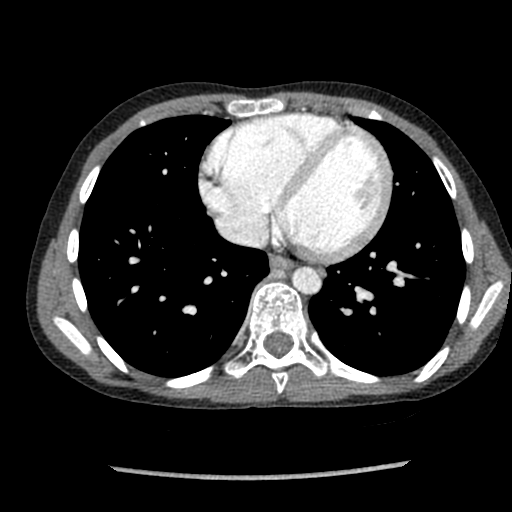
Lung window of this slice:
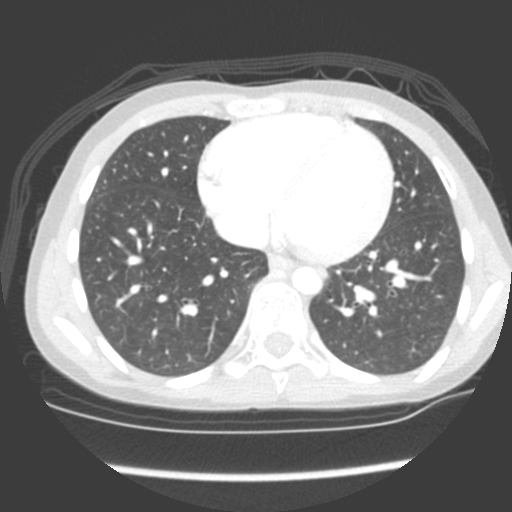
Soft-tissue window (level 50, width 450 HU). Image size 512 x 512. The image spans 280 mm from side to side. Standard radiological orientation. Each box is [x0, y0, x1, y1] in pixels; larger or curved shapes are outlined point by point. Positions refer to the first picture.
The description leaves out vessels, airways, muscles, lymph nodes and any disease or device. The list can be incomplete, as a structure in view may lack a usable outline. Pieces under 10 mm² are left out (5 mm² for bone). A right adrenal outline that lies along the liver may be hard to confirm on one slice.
Axial CT, male aged 12, IV and oral contrast given.
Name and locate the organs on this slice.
Right lung: outline 180,116 209,116 228,121 228,125 205,146 199,158 197,192 217,234 236,246 263,252 268,271 253,286 241,324 219,357 196,371 165,376 132,365 103,335 88,307 78,255 84,210 107,160 136,130 with a hole 130,255 137,255 141,261 130,265 127,262 with a hole 207,275 211,275 213,281 206,286 202,281 with a hole 187,303 198,308 194,316 181,312; 95.6 cm²
Heart: outline 304,112 345,120 363,128 379,142 389,163 390,196 381,225 361,248 335,262 299,258 262,247 237,235 212,214 199,188 199,170 204,153 223,131 256,117; 68.0 cm²
Spinal canal: outline 276,332 281,332 288,335 291,340 291,345 288,351 280,355 271,353 266,346 267,338 271,334
Esophagus: [270, 255, 289, 268]
Left lung: outline 360,118 392,126 429,159 449,197 459,230 465,273 455,314 437,350 424,363 403,373 371,373 344,362 324,344 310,318 310,302 324,286 329,268 352,258 374,239 388,215 394,188 400,184 394,180 392,163 383,144 357,122 with a hole 390,259 395,259 403,271 422,278 407,279 403,288 393,286 393,275 381,269 with a hole 354,285 361,285 375,294 373,303 378,309 375,316 367,312 368,302 359,304 355,301 with a hole 342,305 352,307 353,314 343,315 338,309; 62.9 cm²
Bones: outline 57,317 69,322 81,334 89,345 90,350 88,353 83,353 60,329 54,321 54,319; [67, 230, 77, 261]; [72, 279, 86, 311]; outline 95,167 98,167 97,176 95,178 89,195 85,201 82,202 79,197 80,189 85,179; outline 99,337 102,338 120,357 127,370 126,371 122,371 117,367 101,350 97,341; outline 210,367 211,370 209,372 208,377 204,381 199,383 183,388 175,388 167,384 170,380 187,376; outline 271,283 284,284 297,293 305,322 305,341 316,354 330,363 327,355 312,341 314,332 322,346 335,358 377,380 370,383 350,380 335,374 329,365 318,376 300,362 277,368 259,363 239,377 228,373 226,364 242,353 252,333 250,319 253,299 265,285 with a hole 278,328 289,333 294,341 293,347 279,359 269,354 262,345 264,337; outline 270,98 280,101 283,105 282,108 273,112 256,113 242,118 237,118 233,116 228,110 228,106 230,103 235,100 253,100 257,102; [272, 372, 287, 392]; [369, 110, 380, 118]; outline 445,348 448,349 447,355 440,366 424,380 416,381 416,378 424,367 439,352; outline 434,158 438,159 451,174 456,191 455,197 452,197 446,188 434,163; [457, 287, 470, 323]; [462, 230, 473, 262]; outline 497,282 500,282 502,285 499,292 479,324 476,327 473,327 471,325 472,318 475,315 486,291
Skin surface: outline 299,81 349,82 388,92 435,121 470,163 489,194 511,245 510,301 495,343 485,360 453,387 416,401 356,407 243,409 187,409 117,399 90,389 53,365 38,347 28,323 28,271 48,202 84,136 119,104 156,86 211,82 260,87